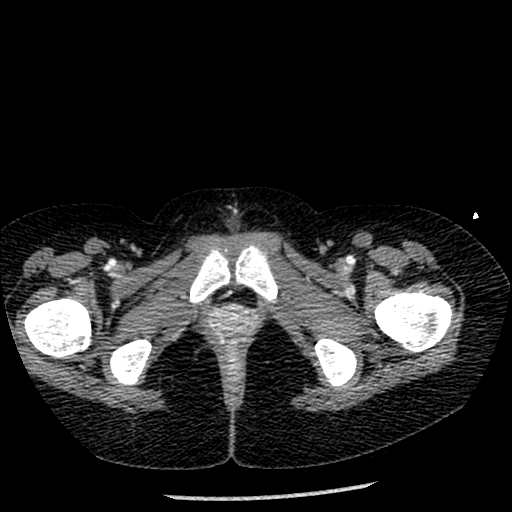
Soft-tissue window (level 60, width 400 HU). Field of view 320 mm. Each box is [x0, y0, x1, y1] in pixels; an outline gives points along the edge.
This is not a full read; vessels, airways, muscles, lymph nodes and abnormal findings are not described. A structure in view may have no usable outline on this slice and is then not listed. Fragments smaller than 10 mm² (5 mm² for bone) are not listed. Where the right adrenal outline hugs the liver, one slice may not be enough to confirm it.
CT, axial slice, 12 y, female, with intravenous and oral contrast.
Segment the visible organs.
[{"structure": "upper right femur", "location": ["outline 58,299 73,300 84,307 89,319 91,339 89,344 80,350 64,355 51,355 39,349 31,341 26,332 25,318 38,306"], "area": "area 11.7 cm²"},
{"structure": "upper left femur", "location": ["outline 401,293 435,296 448,304 450,320 447,329 441,339 431,347 414,352 388,335 378,324 375,315 377,306 384,300"], "area": "area 13.2 cm²"},
{"structure": "remaining bones", "location": ["outline 144,339 149,342 151,345 151,349 147,356 145,364 137,377 137,380 132,384 124,384 118,381 118,379 112,373 110,367 110,359 113,352 121,346 130,342", "outline 212,250 216,250 227,261 229,280 227,283 224,283 214,289 202,300 198,302 193,302 190,300 190,289 204,261", "outline 250,246 256,248 264,256 269,271 277,286 277,294 272,300 264,297 249,285 237,281 236,262 243,250", "outline 323,338 331,339 345,346 353,353 356,360 356,367 353,374 345,383 341,385 332,385 328,381 329,379 323,372 319,359 315,353 315,345 319,340"]},
{"structure": "body surface (skin)", "location": ["outline 244,186 284,190 319,209 354,204 402,204 424,208 456,223 487,249 510,280 510,297 489,359 457,410 432,426 378,451 338,463 299,469 251,469 234,464 189,471 125,467 101,458 74,435 41,394 16,345 1,297 1,229 20,216 49,206 102,203 120,206 141,217 150,217 172,199 193,190"]}]